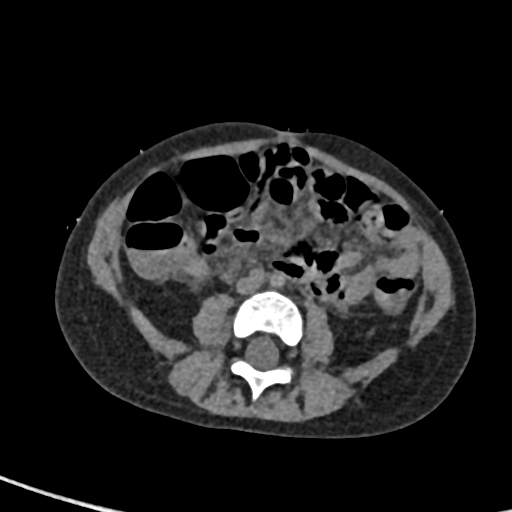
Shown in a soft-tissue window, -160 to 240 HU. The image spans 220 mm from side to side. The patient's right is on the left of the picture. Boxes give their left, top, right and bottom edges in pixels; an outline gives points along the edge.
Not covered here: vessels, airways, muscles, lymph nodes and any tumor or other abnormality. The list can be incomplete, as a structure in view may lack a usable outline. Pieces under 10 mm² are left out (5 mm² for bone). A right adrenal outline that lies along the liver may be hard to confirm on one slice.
Axial CT image, female aged 3.
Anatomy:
Large intestine at outline (141, 222) (172, 222) (183, 226) (207, 264) (208, 279) (196, 283) (174, 280) (156, 283) (140, 277) (128, 261) (123, 247) (123, 236) (128, 227); left=374, top=274, right=415, bottom=314; 10.1 cm². Small intestine: outline (280, 142) (305, 148) (317, 160) (353, 175) (402, 206) (420, 238) (417, 273) (411, 277) (381, 273) (357, 308) (342, 318) (276, 269) (246, 259) (207, 260) (182, 223) (172, 220) (126, 221) (126, 209) (134, 191) (155, 171) (183, 160) (219, 154) (235, 155); 53.2 cm². Bones at outline (238, 361) (246, 363) (259, 372) (266, 372) (278, 369) (288, 370) (290, 374) (290, 379) (289, 381) (284, 383) (275, 382) (266, 386) (254, 398) (253, 391) (249, 382) (243, 376) (234, 373) (231, 369) (232, 365); left=234, top=292, right=301, bottom=345. The skin surface is at outline (228, 121) (256, 123) (286, 132) (329, 133) (358, 142) (395, 165) (441, 211) (467, 265) (476, 323) (472, 350) (462, 374) (448, 395) (428, 414) (393, 431) (354, 438) (286, 437) (211, 428) (160, 415) (120, 399) (99, 385) (74, 356) (56, 314) (55, 285) (64, 247) (84, 207) (117, 169) (150, 146) (197, 126).